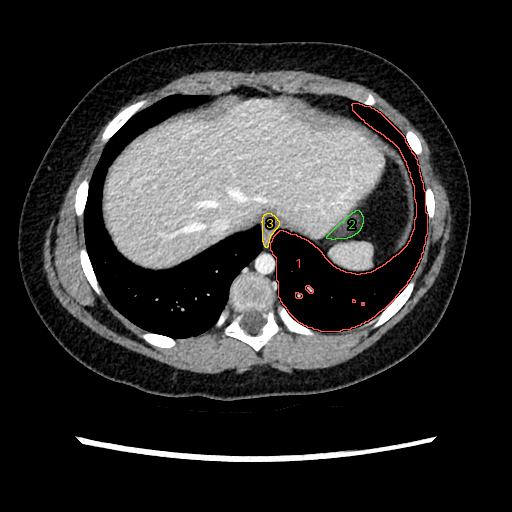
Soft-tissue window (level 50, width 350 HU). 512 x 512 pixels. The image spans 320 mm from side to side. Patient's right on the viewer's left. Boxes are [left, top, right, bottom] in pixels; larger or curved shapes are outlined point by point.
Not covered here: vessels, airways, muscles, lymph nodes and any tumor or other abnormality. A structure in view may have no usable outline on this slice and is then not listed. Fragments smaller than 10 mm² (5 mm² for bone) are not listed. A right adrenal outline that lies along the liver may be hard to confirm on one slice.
Axial CT image, 10 y, female, with intravenous contrast.
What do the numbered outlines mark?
1: left lung
2: stomach
3: esophagus
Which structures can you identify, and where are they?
[{"structure": "vertebral canal", "location": ["[240, 310, 265, 333]"]},
{"structure": "right lung", "location": ["outline 169,96 203,97 203,100 172,111 130,139 111,160 103,176 99,200 101,223 115,251 142,270 164,272 189,262 236,234 258,227 261,235 261,250 231,280 227,300 215,322 204,331 188,337 171,337 149,331 131,321 112,304 92,266 84,230 90,181 106,145 131,118"]},
{"structure": "left lung", "location": ["outline 352,103 370,106 380,112 404,136 415,155 425,191 427,234 413,274 384,309 350,329 320,331 298,322 278,297 276,258 270,250 273,236 279,230 296,234 317,247 337,268 359,274 381,266 407,244 416,216 414,186 399,149 365,123 352,110"]},
{"structure": "esophagus", "location": ["[261, 213, 279, 247]"]},
{"structure": "liver", "location": ["outline 251,98 273,99 309,124 355,124 370,133 381,147 384,162 366,197 322,237 314,237 272,212 264,212 173,265 147,267 131,260 110,235 103,212 104,185 114,161 131,142 165,120 188,116 210,120"]},
{"structure": "spleen", "location": ["[327, 240, 374, 270]"]},
{"structure": "stomach", "location": ["outline 355,210 359,210 363,216 362,226 357,233 347,238 326,238 326,236 340,222"]},
{"structure": "large bowel", "location": ["[389, 159, 400, 173]"]},
{"structure": "bone", "location": ["[75, 181, 87, 214]", "outline 83,250 89,259 95,276 96,285 98,289 97,291 93,288 87,279 81,266 80,253", "outline 142,102 141,105 113,134 107,138 104,138 103,134 114,118 130,106", "[144, 334, 174, 348]", "outline 270,313 273,315 273,319 277,326 277,331 257,350 240,339 232,337 226,333 226,329 233,322 236,321 240,329 246,335 251,337 259,336 263,332 263,328 267,323 268,315", "outline 282,309 292,320 306,328 310,333 303,334 292,331 282,318 280,313", "[365, 95, 373, 104]", "outline 410,284 412,285 411,292 403,305 383,323 376,325 383,312", "[406, 132, 421, 153]", "[426, 189, 434, 216]"]},
{"structure": "body surface (skin)", "location": ["outline 204,42 329,42 367,50 406,74 428,98 448,128 463,160 469,184 470,218 461,269 436,326 419,346 391,367 346,387 313,395 274,395 233,401 163,397 118,383 85,366 60,344 36,311 20,270 18,230 26,194 54,137 78,103 116,68 156,50"]}]